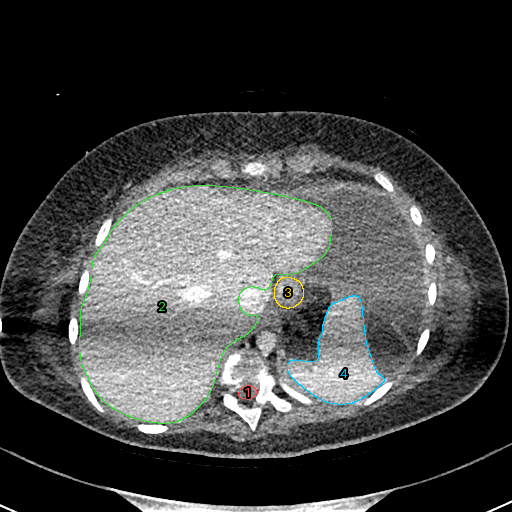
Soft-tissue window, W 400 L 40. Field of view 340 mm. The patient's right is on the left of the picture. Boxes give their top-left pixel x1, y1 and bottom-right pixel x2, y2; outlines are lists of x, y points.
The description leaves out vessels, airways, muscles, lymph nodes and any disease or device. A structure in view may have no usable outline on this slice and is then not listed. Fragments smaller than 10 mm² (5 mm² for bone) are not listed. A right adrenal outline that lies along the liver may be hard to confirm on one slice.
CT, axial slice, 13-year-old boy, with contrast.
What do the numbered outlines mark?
1: spinal canal
2: liver
3: esophagus
4: spleen
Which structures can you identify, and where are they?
Liver: outline [193, 185, 244, 188, 316, 204, 331, 218, 330, 243, 325, 254, 305, 269, 293, 274, 276, 274, 265, 290, 253, 286, 245, 288, 239, 294, 239, 306, 246, 314, 256, 315, 257, 321, 247, 334, 223, 352, 207, 397, 183, 419, 170, 423, 150, 422, 115, 410, 94, 391, 80, 360, 80, 309, 90, 281, 93, 257, 116, 223, 150, 196]. The spinal canal is at x1=238 y1=385 x2=256 y2=399. The esophagus is at x1=274 y1=277 x2=303 y2=308. The spleen is at outline [352, 295, 358, 296, 361, 301, 366, 344, 373, 365, 384, 381, 352, 403, 329, 403, 298, 384, 289, 375, 287, 363, 294, 359, 317, 359, 318, 339, 328, 307]. Bones at x1=69 y1=319 x2=77 y2=341; x1=79 y1=272 x2=88 y2=292; x1=82 y1=379 x2=101 y2=409; x1=96 y1=221 x2=110 y2=244; x1=139 y1=424 x2=165 y2=433; outline [235, 354, 239, 356, 239, 359, 231, 368, 230, 374, 233, 379, 238, 379, 239, 382, 236, 384, 226, 383, 222, 378, 224, 366, 227, 360]; outline [227, 394, 232, 396, 237, 401, 238, 405, 244, 410, 253, 408, 259, 409, 259, 416, 253, 428, 238, 413, 225, 405, 224, 397]; x1=246 y1=164 x2=263 y2=173; outline [261, 370, 264, 370, 272, 378, 272, 392, 278, 398, 287, 402, 290, 406, 289, 409, 282, 411, 277, 409, 268, 400, 261, 403, 256, 399, 260, 388, 257, 376]; x1=284 y1=385 x2=308 y2=403; x1=366 y1=383 x2=390 y2=403; x1=376 y1=175 x2=392 y2=190; x1=410 y1=208 x2=421 y2=223; x1=418 y1=331 x2=428 y2=351; x1=426 y1=245 x2=434 y2=262; x1=428 y1=284 x2=435 y2=302. Skin surface: outline [288, 110, 354, 116, 409, 138, 447, 172, 471, 202, 493, 239, 510, 286, 510, 332, 497, 363, 482, 385, 449, 411, 371, 441, 298, 457, 251, 461, 168, 453, 126, 445, 90, 431, 18, 391, 1, 371, 1, 273, 22, 230, 66, 172, 102, 142, 152, 120, 201, 112].